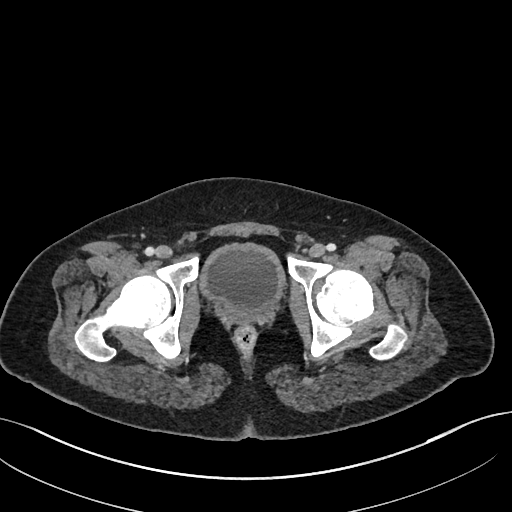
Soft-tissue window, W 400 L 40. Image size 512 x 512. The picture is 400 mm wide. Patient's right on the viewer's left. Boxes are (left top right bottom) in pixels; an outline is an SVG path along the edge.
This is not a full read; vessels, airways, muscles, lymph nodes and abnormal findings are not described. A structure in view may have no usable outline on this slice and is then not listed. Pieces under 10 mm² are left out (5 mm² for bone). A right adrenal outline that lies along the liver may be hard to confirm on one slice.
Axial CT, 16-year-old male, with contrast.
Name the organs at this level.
Head of the right femur, bladder, rectum and head of the left femur.
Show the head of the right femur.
Outline M141 276H152L166 286L170 308L165 318L153 327L111 325L101 332V337L107 346L115 350V354L106 361H96L85 355L76 344L77 331L88 319L104 315L107 307L119 298L122 288L132 279Z.
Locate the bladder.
Outline M242 242L270 248L283 268L285 283L280 300L267 311L249 317H230L204 298L199 289V281L204 264L215 249Z.
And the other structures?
- Rectum: (234 326 256 348)
- Head of the left femur: (317 270 372 326); outline M391 324L398 326L405 333L406 338L397 353L386 359H377L372 356L370 350L385 338L388 332V327Z
- Remaining bones: outline M192 258L197 259V276L193 280L186 282L182 287L183 306L177 328L180 349L176 356L168 358L162 355L144 335V332L148 328L157 326L168 315L172 316L176 309L174 291L168 283L165 284L157 277V271L166 266Z; outline M290 257L331 266L332 271L326 277L324 275L318 277L311 286L312 306L321 320L324 321L326 319L334 325L348 327L351 331L348 336L318 356H314L311 352L313 331L306 300V291L303 285L291 276L288 270V258Z
- Body surface (skin): outline M208 178H255L288 184L366 206L416 232L457 267L481 303L493 333V353L487 366L400 413L368 425L303 439L237 441H208L115 423L65 403L1 369V309L22 273L43 250L103 216L178 186Z